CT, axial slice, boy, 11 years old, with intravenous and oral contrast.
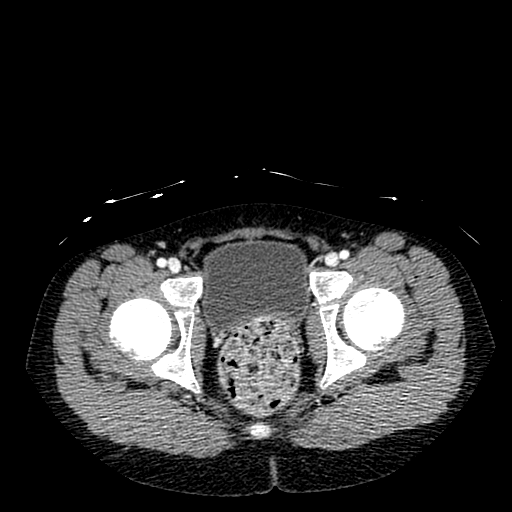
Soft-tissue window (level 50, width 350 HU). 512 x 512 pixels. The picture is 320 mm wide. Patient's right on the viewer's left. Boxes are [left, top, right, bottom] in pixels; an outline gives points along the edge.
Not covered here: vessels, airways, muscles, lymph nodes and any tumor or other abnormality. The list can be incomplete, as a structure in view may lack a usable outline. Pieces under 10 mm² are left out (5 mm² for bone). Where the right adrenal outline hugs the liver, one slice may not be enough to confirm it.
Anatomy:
[{"structure": "right femoral head", "location": ["outline 138,296 156,300 167,312 171,325 171,336 165,350 156,358 145,362 133,361 120,354 109,336 109,322 115,309 124,301"], "area": "12.9 cm²"},
{"structure": "urinary bladder", "location": ["outline 245,241 281,242 302,252 307,298 299,322 257,319 220,332 210,330 204,309 205,259 223,246"], "area": "31.4 cm²"},
{"structure": "rectum", "location": ["outline 258,321 290,322 297,328 301,343 299,384 294,397 281,410 262,418 251,417 235,408 224,395 218,375 220,352 230,334"], "area": "26.2 cm²"},
{"structure": "left femoral head", "location": ["outline 372,286 389,290 400,300 405,310 405,326 402,333 390,348 380,352 368,351 356,345 348,336 344,324 344,310 348,300 356,292"], "area": "12.7 cm²"},
{"structure": "other bones", "location": ["outline 196,276 202,279 202,291 191,310 194,319 189,350 191,368 198,385 198,392 173,380 156,375 151,367 160,358 166,354 173,353 179,347 181,332 174,313 177,311 185,313 191,310 189,306 171,304 164,296 160,286 168,279", "[252, 426, 266, 437]", "outline 313,271 346,272 351,276 352,280 340,297 335,297 330,300 327,300 324,303 320,303 310,287 310,273", "outline 336,303 338,304 335,319 335,330 337,335 347,346 351,346 363,354 366,359 365,363 361,367 346,373 325,387 321,387 320,382 326,371 328,357 326,335 321,321 320,308 322,306"]},
{"structure": "skin surface", "location": ["outline 255,202 302,206 413,232 445,247 467,272 481,303 492,338 487,363 472,391 448,423 411,458 373,481 333,491 273,491 245,497 188,495 140,483 104,461 78,439 54,412 32,379 27,365 28,346 44,292 64,264 90,248 214,208"]}]